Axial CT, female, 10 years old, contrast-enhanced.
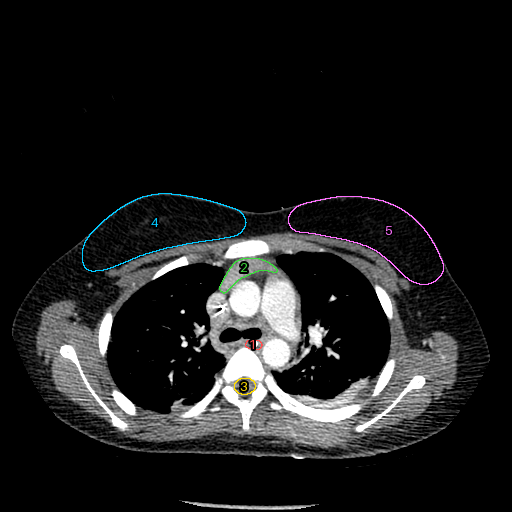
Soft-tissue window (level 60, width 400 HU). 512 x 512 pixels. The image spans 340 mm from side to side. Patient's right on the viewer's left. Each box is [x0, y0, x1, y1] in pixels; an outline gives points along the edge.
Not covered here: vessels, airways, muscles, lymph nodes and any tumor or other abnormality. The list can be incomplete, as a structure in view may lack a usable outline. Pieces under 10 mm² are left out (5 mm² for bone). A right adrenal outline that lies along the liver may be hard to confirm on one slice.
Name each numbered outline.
1: esophagus
2: thymus
3: spinal canal
4: right breast
5: left breast
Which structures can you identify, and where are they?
- Right breast: outline 158,193 192,196 235,208 243,214 245,226 234,236 167,247 103,270 86,269 82,262 82,248 89,234 125,204
- Right lung: outline 192,264 208,264 223,272 218,286 205,301 207,325 195,321 192,328 197,343 193,349 200,352 208,344 223,358 222,366 213,375 209,390 197,401 190,403 184,397 174,399 165,412 142,407 122,392 108,365 114,318 123,305 148,283 with a hole 181,335 188,341 185,348 180,345 with a hole 172,369 174,382 170,384 167,374; [221, 331, 229, 340]
- Thymus: outline 242,258 259,258 265,260 272,264 277,269 277,271 272,272 267,270 259,270 251,273 239,279 226,292 223,293 220,291 219,286 224,276 232,264 235,261
- Spinal canal: [234, 378, 255, 394]
- Esophagus: [245, 339, 262, 349]
- Left lung: outline 300,252 332,254 357,270 373,289 389,329 387,356 379,370 356,379 348,378 347,385 332,397 316,397 310,391 290,393 276,379 277,374 293,368 320,349 328,358 340,358 334,345 341,338 336,337 330,344 325,344 330,328 326,328 320,318 315,318 312,323 303,323 301,294 277,261 279,256 294,256 with a hole 332,293 337,299 329,304 327,299
- Left breast: outline 336,196 383,200 411,215 434,243 443,263 441,275 431,283 419,284 409,280 378,252 365,245 299,232 290,227 288,216 296,206
- Bones: outline 63,345 69,345 74,349 81,371 89,386 100,400 105,404 106,407 127,425 125,428 122,429 113,424 110,415 92,395 92,393 84,383 77,366 69,358 65,358 60,353 60,348; [98, 314, 111, 353]; outline 116,391 122,394 131,402 134,407 133,414 125,412 117,404 113,396 113,393; outline 182,258 185,260 186,263 178,265 163,274 154,277 155,274 164,266; outline 219,380 221,380 219,389 204,409 197,416 187,417 185,414 192,407 200,402 213,389 216,382; outline 259,384 261,384 266,389 266,392 251,411 248,424 249,426 247,429 244,429 242,426 243,422 240,409 234,403 230,402 226,398 222,392 222,389 228,385 234,390 240,401 249,401 252,397 253,391; outline 243,347 255,354 264,371 265,377 269,375 283,392 302,404 320,409 335,409 342,406 356,405 358,409 349,417 337,422 324,422 300,415 283,406 279,409 273,408 272,404 280,406 281,403 268,388 264,377 260,380 253,380 243,375 228,383 223,377 224,370 230,358; [226, 240, 268, 257]; outline 416,375 422,376 425,380 424,384 420,388 415,388 406,392 390,410 361,431 358,431 356,429 359,425 368,422 378,414 382,413 391,405 413,377; outline 389,361 393,361 394,363 391,376 384,387 376,395 374,395 374,390 378,379; outline 377,287 381,288 386,293 391,302 391,316 389,316 382,307 376,292
- Skin surface: outline 154,193 190,195 255,212 332,196 372,197 402,208 432,238 483,331 488,348 487,362 471,393 450,421 433,435 396,451 359,459 143,453 106,445 72,428 49,406 24,363 14,338 16,312 31,287 54,261 120,206